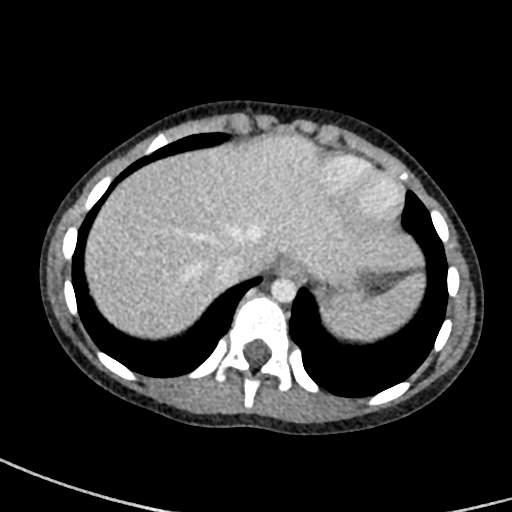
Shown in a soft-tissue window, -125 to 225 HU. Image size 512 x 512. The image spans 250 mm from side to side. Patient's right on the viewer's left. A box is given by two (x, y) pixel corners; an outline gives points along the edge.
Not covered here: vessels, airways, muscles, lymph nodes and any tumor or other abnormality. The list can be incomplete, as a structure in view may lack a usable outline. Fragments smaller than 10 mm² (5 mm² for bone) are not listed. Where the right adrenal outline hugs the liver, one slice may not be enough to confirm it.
Transverse CT slice, girl aged 5, with contrast.
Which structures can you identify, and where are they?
- Right lung: outline (94, 210) (81, 252) (81, 280) (85, 297) (103, 321) (99, 324) (102, 329) (108, 327) (143, 346) (185, 349) (214, 317) (223, 301) (235, 292) (244, 290) (233, 308) (227, 329) (212, 351) (196, 367) (178, 375) (148, 375) (131, 369) (109, 355) (88, 332) (78, 310) (72, 282) (72, 263) (79, 232); outline (197, 134) (219, 134) (224, 135) (225, 138) (211, 145) (192, 147) (190, 149) (176, 151) (174, 153) (164, 155) (156, 159) (152, 159) (124, 175) (124, 173) (134, 163) (136, 163) (139, 160) (151, 156) (157, 150) (169, 144) (173, 144) (183, 138) (195, 136)
- Liver: outline (281, 133) (299, 134) (317, 146) (315, 190) (338, 222) (357, 231) (392, 227) (403, 232) (419, 248) (423, 265) (400, 270) (361, 270) (318, 279) (307, 271) (301, 261) (280, 252) (262, 269) (219, 291) (194, 320) (175, 333) (156, 338) (141, 337) (113, 324) (94, 299) (88, 283) (85, 256) (94, 222) (116, 188) (142, 168) (165, 158)
- Spinal canal: (245, 341)-(269, 364)
- Esophagus: (278, 259)-(301, 275)
- Left lung: outline (410, 192) (427, 211) (443, 248) (447, 268) (443, 319) (431, 348) (404, 379) (368, 395) (335, 393) (315, 381) (306, 370) (304, 352) (290, 332) (292, 308) (301, 292) (308, 294) (312, 302) (309, 318) (313, 332) (318, 337) (323, 336) (324, 346) (329, 349) (329, 341) (342, 354) (379, 354) (397, 348) (415, 331) (424, 319) (430, 298) (430, 255) (402, 222) (406, 196)
- Heart: outline (329, 152) (344, 152) (367, 160) (401, 183) (403, 201) (399, 214) (392, 222) (381, 227) (359, 229) (346, 225) (329, 210) (320, 197) (316, 179) (318, 161)
- Spleen: outline (419, 271) (424, 274) (421, 299) (413, 314) (394, 331) (371, 341) (359, 341) (340, 337) (325, 325) (320, 309) (322, 302) (335, 305) (361, 304)
- Stomach: (322, 273)-(377, 304)
- Skeleton: (63, 228)-(76, 258); (64, 281)-(76, 313); (85, 177)-(109, 208); (98, 353)-(133, 379); (147, 134)-(167, 152); outline (221, 340) (225, 342) (225, 351) (218, 364) (209, 373) (199, 377) (192, 377) (191, 374) (212, 354); outline (255, 298) (266, 298) (273, 302) (283, 315) (287, 338) (286, 363) (290, 382) (287, 389) (280, 389) (282, 380) (279, 376) (261, 370) (272, 356) (272, 351) (260, 337) (243, 345) (243, 357) (248, 364) (246, 369) (227, 365) (221, 372) (223, 379) (217, 378) (220, 366) (230, 351) (230, 333) (234, 328) (239, 311) (246, 303); (245, 380)-(257, 407); outline (296, 350) (298, 350) (300, 353) (303, 369) (317, 387) (315, 391) (310, 391) (306, 389) (296, 380) (289, 358) (291, 354); (370, 383)-(408, 404); (432, 211)-(448, 241); (435, 320)-(451, 350); (448, 267)-(459, 295)
- Outer skin contour: outline (224, 100) (311, 106) (362, 120) (402, 146) (450, 202) (471, 240) (479, 264) (483, 320) (469, 361) (455, 380) (430, 403) (395, 421) (343, 433) (297, 435) (250, 427) (203, 427) (170, 419) (112, 394) (89, 378) (63, 349) (46, 316) (39, 280) (42, 244) (60, 203) (96, 162) (139, 131) (180, 110)